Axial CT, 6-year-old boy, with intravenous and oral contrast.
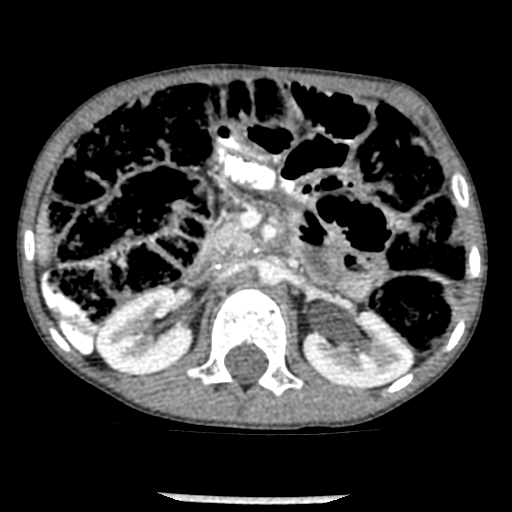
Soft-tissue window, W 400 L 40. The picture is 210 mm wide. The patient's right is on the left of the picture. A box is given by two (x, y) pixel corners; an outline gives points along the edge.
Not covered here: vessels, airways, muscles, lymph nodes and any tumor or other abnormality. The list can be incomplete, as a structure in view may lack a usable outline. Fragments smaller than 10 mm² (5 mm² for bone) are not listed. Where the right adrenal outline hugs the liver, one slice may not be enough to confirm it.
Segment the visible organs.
[{"structure": "liver", "location": ["(36, 200)-(51, 266)"]},
{"structure": "large intestine", "location": ["outline (252, 76) (283, 80) (295, 122) (288, 126) (267, 121) (216, 122) (213, 125) (217, 146) (205, 168) (213, 189) (214, 206) (208, 234) (191, 265) (179, 279) (137, 291) (110, 310) (97, 326) (93, 351) (88, 355) (82, 353) (52, 317) (41, 287) (42, 276) (50, 268) (55, 252) (47, 209) (47, 189) (63, 149) (87, 125) (144, 88) (193, 79)", "outline (379, 99) (399, 106) (431, 142) (457, 202) (465, 237) (467, 264) (453, 324) (444, 343) (427, 355) (414, 349) (366, 304) (366, 296) (380, 273) (395, 233) (391, 216) (363, 191) (352, 168) (352, 150) (370, 129)"]},
{"structure": "right kidney", "location": ["outline (165, 287) (174, 291) (175, 305) (168, 314) (151, 319) (149, 329) (154, 334) (160, 334) (177, 324) (188, 326) (192, 332) (188, 350) (173, 364) (152, 373) (132, 374) (112, 368) (96, 349) (96, 338) (101, 326) (121, 306) (147, 292)"]},
{"structure": "duodenum", "location": ["outline (207, 248) (214, 248) (219, 252) (220, 258) (216, 266) (211, 274) (201, 283) (194, 286) (186, 285) (184, 283) (184, 278) (201, 253)"]},
{"structure": "pancreas", "location": ["(210, 219)-(261, 257)"]},
{"structure": "small intestine", "location": ["outline (293, 78) (365, 96) (371, 103) (369, 123) (351, 144) (347, 164) (358, 191) (389, 216) (392, 233) (360, 302) (314, 283) (294, 255) (278, 255) (272, 250) (272, 241) (282, 228) (275, 201) (226, 185) (215, 179) (210, 171) (219, 150) (216, 133) (219, 126) (264, 123) (290, 128) (295, 124) (289, 86)"]},
{"structure": "spinal canal", "location": ["(226, 344)-(266, 383)"]},
{"structure": "left kidney", "location": ["outline (362, 311) (372, 312) (379, 317) (413, 354) (411, 366) (405, 374) (374, 387) (352, 387) (329, 380) (311, 365) (303, 351) (304, 339) (312, 333) (335, 346) (343, 343) (353, 346) (366, 344) (370, 338) (357, 321) (357, 316)"]},
{"structure": "bones", "location": ["(24, 230)-(34, 259)", "(50, 329)-(69, 350)", "outline (245, 289) (258, 290) (279, 308) (285, 325) (284, 366) (302, 382) (300, 387) (288, 387) (277, 395) (260, 384) (259, 380) (266, 372) (269, 360) (260, 347) (246, 339) (231, 347) (224, 356) (223, 363) (230, 381) (204, 383) (201, 377) (188, 374) (189, 370) (209, 360) (214, 321) (224, 302) (231, 295)", "(388, 374)-(412, 392)", "(446, 321)-(464, 350)", "(452, 175)-(468, 206)", "(469, 247)-(480, 276)"]},
{"structure": "skin surface", "location": ["outline (220, 63) (324, 69) (401, 82) (421, 94) (435, 110) (473, 180) (487, 241) (486, 284) (475, 329) (463, 351) (438, 379) (376, 419) (347, 427) (266, 433) (197, 426) (154, 417) (118, 401) (68, 369) (43, 342) (29, 317) (17, 270) (17, 224) (28, 177) (48, 138) (76, 108) (113, 84) (151, 72)"]}]